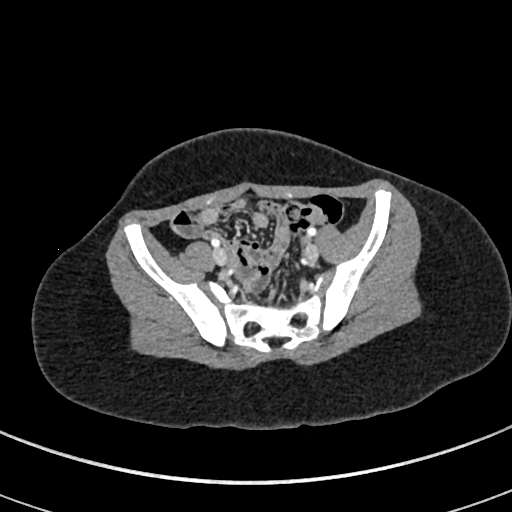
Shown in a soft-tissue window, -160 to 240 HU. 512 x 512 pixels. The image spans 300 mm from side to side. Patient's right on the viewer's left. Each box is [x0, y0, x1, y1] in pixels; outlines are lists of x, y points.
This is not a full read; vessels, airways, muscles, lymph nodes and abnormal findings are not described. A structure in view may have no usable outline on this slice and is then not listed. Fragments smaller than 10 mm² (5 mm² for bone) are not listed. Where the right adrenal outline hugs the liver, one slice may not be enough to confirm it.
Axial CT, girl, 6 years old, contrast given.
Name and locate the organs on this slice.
| Label | Position |
|---|---|
| Small bowel | outline 241,197 246,200 246,207 235,208 223,216 219,215 214,222 204,227 201,236 198,238 181,237 170,227 169,223 171,218 183,208 194,214 197,214 206,208 225,204; outline 259,200 272,200 280,204 290,240 278,266 272,272 268,284 260,293 253,294 241,285 234,274 228,261 233,252 228,240 254,240 260,244 262,249 266,249 272,244 276,216 274,214 269,216 265,228 255,225 251,216 254,211 260,211 256,204 |
| Large bowel | outline 206,230 211,230 220,234 228,244 231,253 229,253 225,249 217,238 213,237 210,239 204,239 202,236; [283, 193, 344, 235] |
| Bone | outline 131,224 139,225 144,243 151,257 171,280 184,285 194,283 217,308 226,332 222,345 216,345 205,339 178,301 140,265 124,230 126,226; outline 210,282 222,288 230,300 228,302 237,306 248,305 291,310 317,296 320,303 319,319 315,325 317,334 311,339 301,341 292,348 284,347 292,339 290,336 275,334 261,338 261,341 268,346 268,351 241,345 235,341 235,336 230,329 224,310 226,304 220,301 212,291 with a hole 296,314 306,318 306,324 303,327 290,324 289,321 with a hole 248,321 259,324 261,329 247,338 243,334 243,326; [314, 278, 321, 290]; outline 378,190 391,194 384,237 364,268 345,315 332,328 326,330 323,328 326,292 333,281 338,265 353,259 367,241 374,222 375,193 |
| Body surface (skin) | outline 237,127 275,129 317,140 439,190 463,205 488,233 510,272 510,337 497,355 482,369 408,409 336,425 274,431 147,425 87,409 56,391 38,365 31,333 32,305 47,269 106,214 134,175 155,156 190,138 |